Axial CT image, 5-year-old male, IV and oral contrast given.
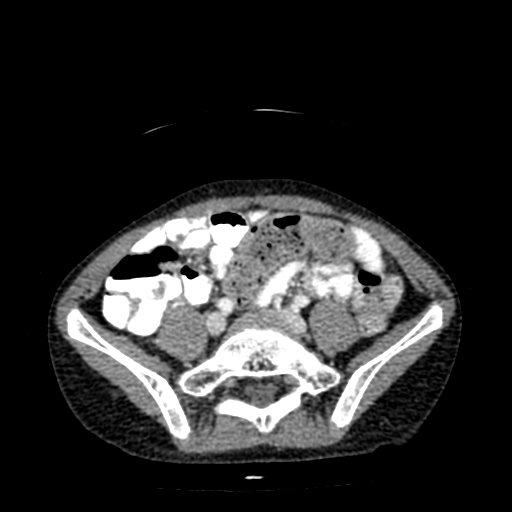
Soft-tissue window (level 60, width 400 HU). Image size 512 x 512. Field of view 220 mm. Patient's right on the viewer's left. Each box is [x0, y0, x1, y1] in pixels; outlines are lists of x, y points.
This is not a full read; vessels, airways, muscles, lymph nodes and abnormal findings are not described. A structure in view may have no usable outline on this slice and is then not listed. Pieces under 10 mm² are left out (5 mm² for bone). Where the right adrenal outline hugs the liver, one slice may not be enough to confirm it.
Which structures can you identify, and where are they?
| Organ or tissue | Where |
|---|---|
| Small intestine | outline 219,209 263,209 269,212 244,228 229,257 223,277 210,291 209,301 200,306 186,305 172,309 170,305 184,293 181,252 169,242 156,243 145,251 134,251 132,248 141,237 165,222 189,216 199,217; outline 352,224 371,233 381,245 385,265 383,272 366,266 357,266 353,271 349,299 346,302 340,302 330,298 315,299 309,296 303,283 304,272 300,271 288,281 284,296 275,296 264,308 256,304 266,284 288,263 295,261 326,265 349,263 355,257 359,244; about 17.3 cm² on this slice |
| Large intestine | outline 161,244 172,246 179,253 180,295 165,306 158,327 152,334 139,336 115,328 103,318 101,312 106,276 125,254 148,253; outline 277,212 298,212 340,220 355,236 355,253 342,263 305,259 287,261 265,282 252,302 239,309 221,288 230,260 248,227; outline 358,268 365,268 378,274 397,274 403,278 402,296 388,327 374,338 364,337 356,324 352,296; about 28.0 cm² on this slice |
| Skeleton | outline 73,309 76,309 105,341 140,365 155,372 167,382 175,394 187,421 190,430 186,437 180,438 170,431 153,396 126,366 107,353 69,335 67,316; outline 246,328 271,329 287,336 336,372 338,381 315,394 303,391 299,395 299,404 268,431 261,431 248,419 220,413 217,408 228,399 265,408 300,385 291,374 230,375 204,395 182,389 179,381 186,372 213,357 223,343; outline 434,305 441,308 441,325 392,355 373,375 349,422 339,427 332,421 331,417 353,373 398,342 417,325 |
| Outer skin contour | outline 238,178 302,180 341,194 407,234 432,255 452,279 462,306 457,356 433,412 420,431 408,441 376,453 349,458 253,466 170,464 134,457 110,446 85,429 68,408 54,376 46,333 50,304 61,281 87,254 146,212 196,186 |